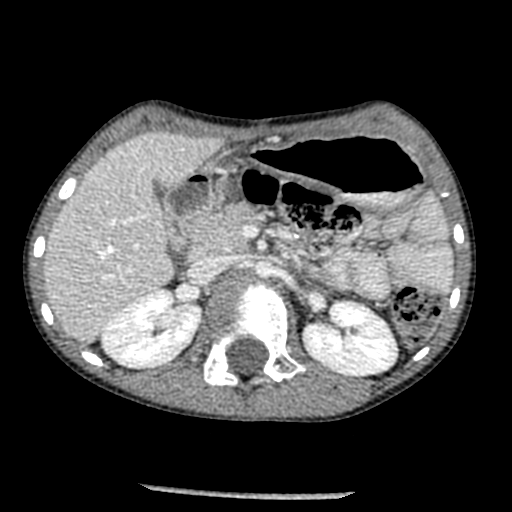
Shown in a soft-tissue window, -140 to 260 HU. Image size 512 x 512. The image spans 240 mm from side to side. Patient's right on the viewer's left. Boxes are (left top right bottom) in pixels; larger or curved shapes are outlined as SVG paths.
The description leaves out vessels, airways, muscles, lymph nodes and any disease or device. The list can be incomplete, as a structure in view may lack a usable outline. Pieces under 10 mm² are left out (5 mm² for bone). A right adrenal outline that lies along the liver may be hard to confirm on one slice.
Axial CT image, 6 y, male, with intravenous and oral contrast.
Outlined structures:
| Organ or tissue | Where |
|---|---|
| Spinal canal | (227 336 270 371) |
| Liver | outline M153 131L192 137H227L206 159L169 186L164 188L155 179L152 182L163 220L164 250L171 263V278L108 312L90 343L74 341L54 315L44 287L45 252L50 230L86 172L104 154L133 136Z |
| Stomach | outline M352 132L381 133L396 138L425 170L429 178L427 189L395 210L376 212L344 200L332 189L268 169L246 157L247 151L254 147L280 144L296 136Z |
| Pancreas | outline M241 201H246L254 206L259 214V219L256 223L245 225L241 231L251 243L252 249L249 252L217 253L196 261L189 260L187 258L188 246L204 222L215 212Z |
| Duodenum | outline M208 163L211 164L212 179L210 210L193 234L180 240H172L167 233L165 225L164 194L188 174Z |
| Small intestine | outline M431 188L444 210L451 237L454 272L449 289L434 290L403 283L383 299L373 300L354 292L336 291L323 283L314 266L313 249L323 252L356 245L366 227L364 212L394 214Z |
| Large intestine | outline M247 166L326 190L355 207L363 218L358 239L352 243L322 248L286 231L275 215L242 196L239 182Z; outline M404 286H412L430 292H443L447 295L445 309L435 333L427 343L410 352L406 351L398 337L389 307L391 294Z |
| Right kidney | outline M159 289L169 290L184 304L199 307L201 319L193 337L167 363L143 368L118 363L105 352L100 342L104 320L144 294Z |
| Left kidney | outline M341 300L361 303L385 320L398 347L397 357L388 369L365 376L346 375L325 367L306 351L302 342V331L309 323L326 324L341 335L353 331L330 320V307Z |
| Skeleton | (33 236 45 257); (41 303 53 324); (58 178 75 199); (82 351 102 366); outline M232 334L233 339L225 346L224 354L227 364L226 371L232 374L236 378L237 382L235 384L212 385L204 379V365L213 345L219 343L222 338Z; outline M258 284L272 289L281 298L286 310L285 348L288 349L287 354L305 368L289 378H282L280 381L274 380L263 370L269 358L266 345L251 333L237 332L240 326L237 322L242 316L238 309L243 299L241 296L250 285L254 287Z; (414 347 428 360); (449 288 459 308); (453 224 463 243) |
| Outer skin contour | outline M147 100H164L202 112L241 118L313 112L382 100L402 108L417 119L436 140L459 180L469 207L475 239L473 299L465 325L446 356L417 382L379 405L352 417L322 423L223 421L169 413L102 389L67 366L42 338L26 301L22 257L28 228L44 194L84 143L113 116Z |